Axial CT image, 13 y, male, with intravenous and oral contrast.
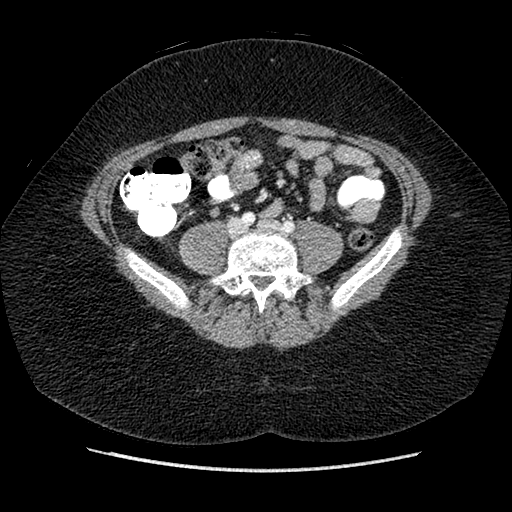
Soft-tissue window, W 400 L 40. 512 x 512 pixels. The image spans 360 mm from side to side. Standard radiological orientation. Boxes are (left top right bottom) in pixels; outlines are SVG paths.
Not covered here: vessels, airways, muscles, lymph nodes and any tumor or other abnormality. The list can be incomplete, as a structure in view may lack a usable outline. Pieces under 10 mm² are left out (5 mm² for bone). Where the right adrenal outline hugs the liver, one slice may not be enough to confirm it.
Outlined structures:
Small bowel: outline M248 148H255L259 150L262 155L263 160L254 169L259 176V182L254 187L241 191L234 197L219 203L211 204L209 202L211 197L207 190L208 182L213 177L226 174L234 162L233 158Z; outline M278 197L284 204V209L282 212L275 217L260 218L258 216L260 212L267 207L274 199Z; outline M282 134L302 140L345 144L368 152L374 159L373 165L382 172L381 181L385 188L374 220L369 223L349 221L346 219L347 212L336 205H324L319 211H311L308 207L310 194L307 184L316 176V158L299 157L298 176L294 178L285 167L294 149L279 147L275 143Z; area 38.2 cm²
Large bowel: outline M228 137H240L245 144L229 159L223 173L212 175L206 180H199L193 175L190 177L189 193L182 201L172 205L176 212V222L171 230L158 237L141 230L136 220L138 212L128 208L120 196V183L126 171L135 165L149 170L158 156L180 157L191 144Z; outline M357 227L367 228L376 236V240L374 243L364 251H357L351 248L348 244V235L352 230Z; area 31.4 cm²
Bone: outline M131 252L144 261L151 268L171 280L179 287L187 299L185 306L181 307L177 305L153 284L138 275L129 265V259L127 256Z; outline M250 234L278 235L283 238L294 249L297 271L310 279L288 298L280 291L272 290L265 298L261 311L251 289L245 294L244 290L238 294H231L226 291L222 282L213 281L227 271L232 245Z with a hole M250 274L273 275L275 279L260 291L248 279Z; outline M396 230L401 238V244L397 251L376 274L367 279L358 287L344 303L335 307L332 299L337 290L377 254L389 237Z
Body surface (skin): outline M257 37L310 40L332 46L361 58L391 78L476 164L509 213L510 294L487 363L464 399L434 419L403 433L373 441L340 444L292 441L271 434L212 447L147 443L98 427L49 401L36 386L18 349L1 294V224L39 169L90 107L134 70L176 50Z